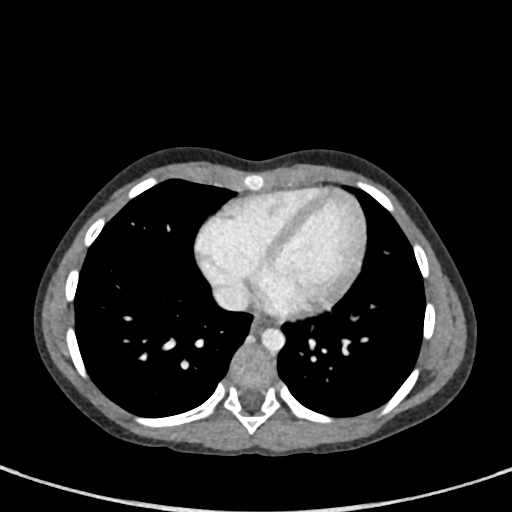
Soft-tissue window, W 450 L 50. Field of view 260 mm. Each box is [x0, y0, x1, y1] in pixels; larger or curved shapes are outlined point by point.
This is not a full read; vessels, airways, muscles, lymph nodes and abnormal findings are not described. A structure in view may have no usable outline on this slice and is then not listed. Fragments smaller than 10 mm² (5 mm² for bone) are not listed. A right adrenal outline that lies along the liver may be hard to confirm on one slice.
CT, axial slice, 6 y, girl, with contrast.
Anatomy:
[{"structure": "spinal canal", "location": ["outline 249,388 256,388 260,390 265,396 264,402 260,408 255,412 250,412 246,410 238,401 240,395"]},
{"structure": "right lung", "location": ["outline 173,179 223,188 233,193 200,224 193,239 193,259 209,286 214,302 228,312 248,314 251,321 247,334 229,360 225,374 203,402 180,413 146,417 132,413 113,401 90,377 76,337 74,299 88,250 107,223 131,200 with a hole 170,337 177,343 171,350 163,351 160,347 with a hole 199,337 204,339 204,345 196,348 193,343 with a hole 184,358 190,363 187,370 179,366"], "area": "71.8 cm²"},
{"structure": "left lung", "location": ["outline 358,191 369,195 389,214 411,247 423,285 423,324 413,366 389,398 354,415 330,415 307,407 292,394 278,372 278,357 288,342 284,326 305,323 309,334 306,340 307,359 312,364 319,360 315,353 318,340 313,335 316,320 336,314 334,307 364,270 369,243 368,221 with a hole 351,311 361,315 354,324 347,320 with a hole 362,335 370,337 368,343 357,343 with a hole 340,337 354,340 350,347 352,354 348,357 339,352"], "area": "42.9 cm²"},
{"structure": "heart", "location": ["outline 321,186 350,194 357,201 365,223 361,264 342,295 327,309 294,320 280,319 253,309 222,307 214,298 211,285 195,258 195,243 203,225 224,204 241,196"], "area": "46.7 cm²"},
{"structure": "esophagus", "location": ["[253, 315, 277, 335]"]},
{"structure": "bones", "location": ["[65, 271, 77, 300]", "outline 70,329 73,331 75,336 75,341 83,364 84,375 82,375 78,371 69,352 66,337", "[85, 219, 103, 245]", "[129, 178, 155, 197]", "outline 220,383 224,389 223,395 213,407 211,412 206,416 177,425 159,427 145,425 137,420 165,418 192,410 203,404 215,392", "outline 232,387 235,389 237,394 237,400 240,405 238,413 241,416 263,416 265,413 262,411 261,408 265,401 266,394 270,388 273,389 275,400 279,405 269,416 256,427 252,433 250,433 237,416 224,405 229,397 230,388", "[244, 176, 262, 189]", "outline 284,386 302,406 313,412 325,416 330,420 328,422 318,422 296,415 281,396 280,391", "outline 359,183 372,186 380,191 390,201 392,209 390,210 385,207 367,191 360,187 358,185", "outline 415,370 417,370 417,377 410,390 394,407 389,411 383,413 388,403", "[415, 246, 428, 276]", "[424, 304, 435, 338]"]},
{"structure": "skin surface", "location": ["outline 174,147 210,148 248,159 270,158 301,150 335,150 363,158 395,179 414,198 434,227 463,280 473,307 475,355 469,375 454,398 427,419 370,445 333,455 277,458 255,455 207,457 136,447 109,434 80,411 54,381 36,345 34,306 41,278 68,228 107,182 136,160"]}]